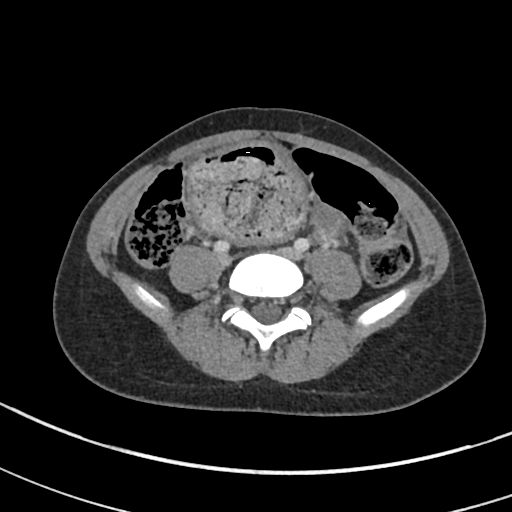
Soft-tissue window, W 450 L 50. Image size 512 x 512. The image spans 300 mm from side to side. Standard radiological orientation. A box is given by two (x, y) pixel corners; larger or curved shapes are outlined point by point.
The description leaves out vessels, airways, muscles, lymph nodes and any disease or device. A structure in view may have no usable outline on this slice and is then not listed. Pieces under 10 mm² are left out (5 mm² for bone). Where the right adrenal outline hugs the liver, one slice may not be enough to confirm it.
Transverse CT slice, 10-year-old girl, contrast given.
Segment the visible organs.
Large intestine: outline (258, 138) (274, 140) (288, 148) (301, 145) (323, 150) (355, 162) (376, 175) (400, 204) (395, 235) (406, 239) (413, 253) (413, 262) (406, 273) (389, 285) (368, 285) (362, 277) (360, 249) (349, 222) (318, 201) (309, 203) (298, 232) (281, 243) (236, 245) (194, 225) (169, 264) (162, 269) (144, 269) (128, 256) (123, 240) (128, 216) (140, 193) (161, 168) (196, 154); about 83.0 cm² on this slice. Skeleton at (137, 286)-(162, 307); outline (234, 307) (243, 310) (263, 325) (272, 325) (284, 320) (291, 312) (292, 308) (298, 307) (307, 312) (311, 322) (305, 328) (293, 329) (283, 333) (274, 339) (269, 347) (264, 350) (260, 347) (256, 337) (248, 330) (232, 323) (230, 316) (222, 320) (223, 315) (229, 309); outline (264, 253) (280, 256) (293, 263) (301, 273) (301, 285) (289, 295) (280, 297) (247, 295) (232, 289) (229, 283) (236, 266) (250, 256); outline (401, 290) (404, 290) (406, 292) (405, 298) (392, 311) (374, 322) (366, 325) (359, 321) (359, 318) (364, 312). Outer skin contour: outline (245, 106) (302, 110) (348, 126) (394, 158) (444, 208) (471, 261) (486, 317) (481, 349) (473, 364) (457, 380) (417, 403) (386, 413) (304, 417) (190, 410) (134, 401) (96, 385) (68, 359) (54, 328) (53, 292) (70, 234) (88, 201) (124, 165) (170, 132) (211, 112).